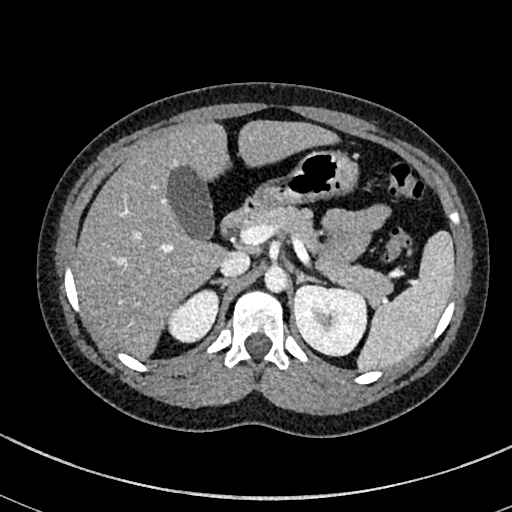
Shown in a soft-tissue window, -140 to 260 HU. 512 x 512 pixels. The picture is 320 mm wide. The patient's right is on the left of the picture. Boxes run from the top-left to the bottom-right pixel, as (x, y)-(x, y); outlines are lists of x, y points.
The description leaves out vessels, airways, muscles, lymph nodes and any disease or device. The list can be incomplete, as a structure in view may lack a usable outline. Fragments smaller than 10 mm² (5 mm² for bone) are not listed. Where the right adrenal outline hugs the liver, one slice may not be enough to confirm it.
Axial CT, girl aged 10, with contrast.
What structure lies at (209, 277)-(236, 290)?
Right adrenal gland.
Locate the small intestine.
Outline (376, 203) (388, 205) (390, 215) (372, 233) (371, 241) (365, 252) (351, 263) (328, 255) (322, 247) (322, 242) (326, 235) (326, 230) (321, 222) (324, 214) (332, 207) (357, 211); 10.8 cm².
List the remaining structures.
- Spinal canal: outline (253, 333) (263, 333) (267, 335) (270, 340) (270, 348) (267, 353) (263, 356) (252, 356) (248, 353) (245, 348) (246, 338)
- Liver: outline (200, 122) (217, 122) (224, 127) (229, 170) (208, 182) (191, 162) (174, 163) (165, 175) (163, 198) (178, 229) (190, 242) (217, 244) (225, 248) (225, 253) (212, 273) (173, 307) (153, 351) (140, 359) (102, 341) (83, 313) (74, 275) (80, 231) (97, 194) (126, 159) (158, 136); outline (253, 120) (311, 123) (331, 131) (339, 141) (328, 145) (307, 147) (279, 161) (253, 169) (245, 163) (238, 147) (238, 136) (242, 127); 95.6 cm²
- Gallbladder: outline (179, 163) (190, 163) (206, 181) (214, 215) (214, 232) (205, 241) (193, 241) (184, 234) (166, 201) (164, 189) (168, 172) (172, 166); 11.4 cm²
- Spleen: outline (439, 230) (448, 231) (453, 241) (453, 281) (443, 311) (425, 340) (411, 353) (387, 367) (361, 371) (356, 360) (378, 308) (393, 301) (418, 279) (423, 245) (430, 235); 25.2 cm²
- Stomach: outline (328, 149) (347, 152) (357, 162) (360, 177) (354, 192) (330, 200) (284, 204) (270, 208) (264, 207) (256, 200) (254, 192) (259, 186) (287, 174) (309, 153); 16.0 cm²
- Pancreas: outline (284, 206) (310, 208) (322, 251) (338, 262) (369, 268) (386, 275) (394, 284) (393, 292) (384, 295) (379, 305) (373, 309) (360, 291) (335, 283) (322, 275) (315, 267) (315, 257) (304, 242) (274, 223) (253, 225) (238, 233) (243, 244) (261, 246) (259, 255) (252, 255) (234, 246) (234, 234) (237, 228) (249, 217) (261, 211); 15.7 cm²
- Duodenum: outline (248, 196) (252, 196) (263, 208) (248, 216) (238, 225) (233, 232) (232, 240) (230, 242) (222, 241) (218, 237) (219, 221) (226, 214) (237, 209); 3.5 cm²
- Large intestine: outline (394, 226) (397, 226) (408, 233) (413, 238) (413, 244) (410, 247) (404, 249) (397, 257) (389, 263) (384, 263) (380, 260) (380, 257) (384, 250) (384, 245) (390, 233) (390, 230); outline (396, 160) (406, 161) (412, 169) (412, 174) (417, 179) (422, 180) (425, 183) (425, 195) (421, 200) (408, 197) (399, 201) (394, 199) (389, 194) (388, 168); 7.5 cm²
- Left adrenal gland: (294, 268)-(327, 283)
- Right kidney: outline (202, 289) (213, 290) (217, 294) (218, 305) (214, 321) (206, 333) (199, 339) (192, 342) (177, 341) (171, 336) (168, 330) (170, 316) (181, 303); 7.6 cm²
- Left kidney: outline (302, 285) (344, 288) (358, 292) (364, 298) (367, 308) (365, 329) (349, 353) (339, 356) (326, 355) (303, 338) (296, 325) (294, 313) (295, 291); 16.7 cm²
- Bones: outline (68, 269) (71, 272) (75, 286) (78, 305) (77, 309) (75, 309) (71, 304) (65, 290) (65, 276); outline (121, 353) (137, 360) (146, 369) (143, 371) (139, 371) (128, 367) (119, 358) (118, 355); outline (252, 292) (261, 292) (271, 296) (281, 307) (283, 352) (288, 359) (285, 369) (281, 369) (274, 362) (264, 358) (271, 349) (273, 342) (265, 333) (257, 331) (251, 332) (243, 341) (249, 357) (239, 360) (231, 367) (225, 363) (226, 354) (232, 347) (230, 342) (216, 351) (208, 352) (207, 350) (223, 330) (229, 330) (230, 336) (232, 338) (234, 336) (233, 318) (236, 304) (241, 297); outline (288, 336) (290, 336) (294, 340) (305, 354) (307, 358) (306, 361) (300, 360) (286, 348) (285, 343); (355, 371)-(381, 384); outline (451, 303) (453, 303) (453, 311) (450, 320) (441, 333) (435, 337) (434, 334) (438, 322) (446, 308); (450, 213)-(458, 222)
- Skin surface: outline (236, 82) (313, 86) (350, 94) (389, 108) (417, 125) (454, 160) (479, 199) (487, 226) (489, 281) (477, 334) (447, 381) (422, 403) (390, 421) (337, 437) (305, 437) (258, 425) (204, 432) (167, 429) (131, 417) (100, 398) (73, 373) (50, 337) (38, 300) (36, 257) (46, 208) (65, 170) (101, 132) (134, 110) (188, 90)